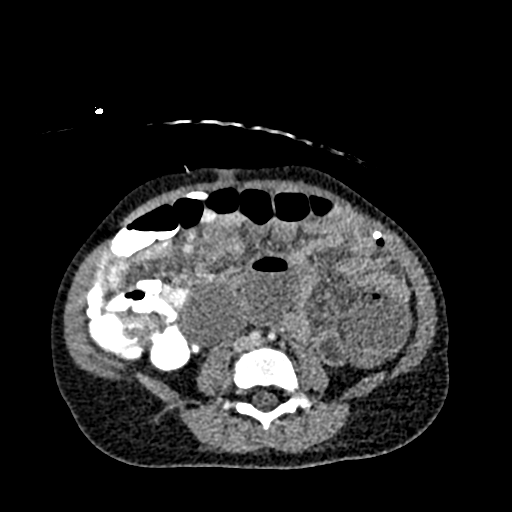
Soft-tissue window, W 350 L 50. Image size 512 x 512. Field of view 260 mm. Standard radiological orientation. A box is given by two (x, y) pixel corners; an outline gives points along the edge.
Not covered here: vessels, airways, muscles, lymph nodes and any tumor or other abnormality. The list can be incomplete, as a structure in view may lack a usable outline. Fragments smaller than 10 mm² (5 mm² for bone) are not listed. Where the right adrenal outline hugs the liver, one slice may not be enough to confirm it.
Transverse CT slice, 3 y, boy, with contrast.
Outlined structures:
| Label | Position |
|---|---|
| Small intestine | outline (243, 186) (310, 191) (348, 206) (377, 228) (388, 241) (409, 284) (410, 301) (407, 303) (383, 292) (365, 293) (343, 320) (341, 331) (347, 360) (339, 366) (324, 363) (279, 326) (246, 329) (209, 347) (191, 340) (177, 323) (147, 313) (112, 310) (86, 317) (83, 296) (88, 280) (124, 224) (157, 204) (192, 191) (206, 194) (206, 206) (213, 214) (234, 214) (240, 208) (240, 189) |
| Large intestine | outline (119, 311) (143, 314) (161, 322) (176, 324) (188, 340) (199, 346) (200, 352) (184, 365) (169, 371) (162, 371) (147, 360) (129, 362) (105, 353) (92, 338) (89, 321); (207, 186)-(239, 214); outline (369, 292) (386, 294) (404, 302) (412, 314) (411, 328) (404, 346) (394, 357) (375, 368) (358, 369) (349, 361) (343, 327) (350, 312) |
| Bones | (234, 348)-(297, 390); outline (292, 398) (304, 398) (309, 405) (303, 407) (300, 404) (298, 404) (294, 411) (284, 412) (278, 415) (270, 421) (266, 429) (257, 418) (245, 413) (240, 413) (236, 408) (236, 405) (238, 403) (247, 403) (257, 410) (267, 413) (274, 410) (278, 406) |
| Skin surface | outline (287, 165) (312, 167) (336, 178) (397, 223) (426, 256) (441, 286) (448, 323) (449, 380) (438, 414) (424, 431) (397, 449) (373, 457) (305, 468) (143, 467) (104, 453) (76, 423) (60, 393) (52, 363) (52, 311) (58, 287) (72, 258) (106, 215) (127, 194) (149, 180) (203, 167) |